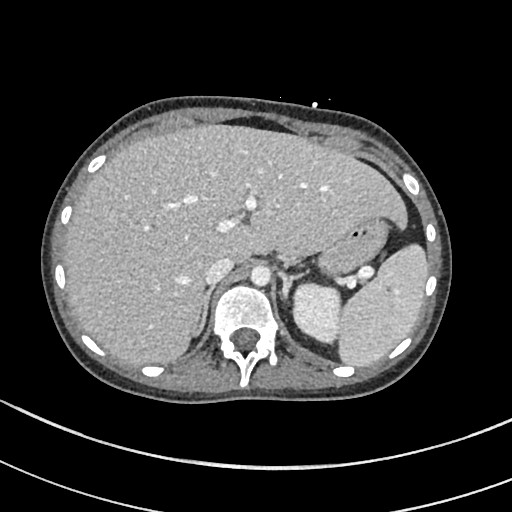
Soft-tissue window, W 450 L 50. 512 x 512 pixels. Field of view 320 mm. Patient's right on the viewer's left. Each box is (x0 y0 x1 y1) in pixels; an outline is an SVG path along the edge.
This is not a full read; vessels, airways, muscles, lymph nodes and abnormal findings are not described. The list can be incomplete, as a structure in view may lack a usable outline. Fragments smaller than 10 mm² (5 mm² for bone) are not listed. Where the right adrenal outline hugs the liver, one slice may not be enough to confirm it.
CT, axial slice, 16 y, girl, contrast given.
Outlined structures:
- Liver: outline M206 125L253 128L305 138L369 166L399 194L407 213L406 226L401 229L388 217L376 216L364 219L332 244L306 256L270 250L263 254H250L240 263L222 257L213 262L205 274L184 351L177 358L160 365L126 363L94 341L81 327L71 308L63 260L68 223L91 179L118 152L147 137Z
- Right adrenal: outline M212 284L215 285L208 300L203 328L197 336H193L192 327L201 298L204 292Z
- Vertebral canal: (232 327 257 349)
- Left adrenal: outline M308 268L309 271L306 274L292 281L287 292V298L283 299V280L277 275V271L280 270L286 274L294 275L301 273Z
- Left kidney: (293 283 340 343)
- Stomach: outline M376 218L385 220L388 225L386 241L378 253L365 263L341 275L334 277H325L322 275L318 270L317 257L323 251L344 239L356 227Z
- Spleen: outline M414 243L425 254L426 279L413 325L378 358L361 365L344 362L338 351V332L345 304L378 276L380 267L390 256Z
- Bone: (55 265 64 288); (61 206 71 223); (82 335 104 355); (88 156 105 172); (142 366 163 376); outline M240 286L254 289L264 295L277 324L273 339V352L277 359L275 363H270L271 352L269 350L254 364L244 386L240 385V367L234 359L224 355L221 348L222 339L214 331L215 310L220 298L227 291Z with a hole M243 326L251 327L260 334L256 344L257 352H250L245 359L239 352L233 350L234 346L229 340V335L235 329Z; (333 365 353 376); (389 338 410 358); (404 174 419 194); (425 276 435 295); (426 224 435 241)
- Body surface (skin): outline M174 96H242L347 112L381 127L413 159L427 179L447 225L451 243V282L445 308L431 342L404 375L378 391L350 399L277 401L241 398L215 403H171L128 393L101 381L70 352L52 318L40 270L42 236L52 203L70 169L103 132L135 108Z